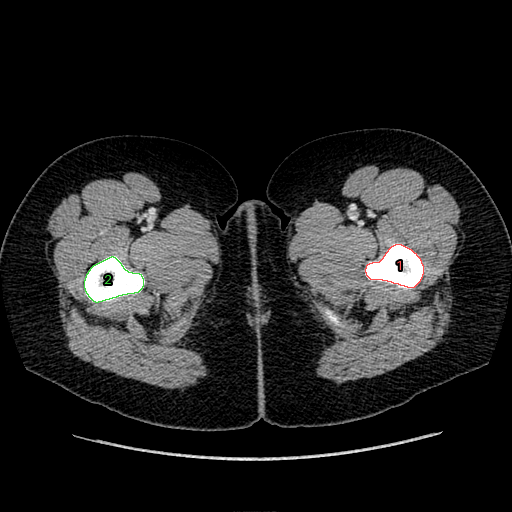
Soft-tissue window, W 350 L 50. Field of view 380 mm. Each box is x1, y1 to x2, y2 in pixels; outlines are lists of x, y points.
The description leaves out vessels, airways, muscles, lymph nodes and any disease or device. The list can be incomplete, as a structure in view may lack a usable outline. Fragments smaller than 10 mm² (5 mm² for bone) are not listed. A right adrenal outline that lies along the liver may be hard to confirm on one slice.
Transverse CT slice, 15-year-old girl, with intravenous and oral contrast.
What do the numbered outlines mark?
1: left proximal femur
2: right proximal femur
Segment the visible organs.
Right proximal femur: x1=84 y1=256 x2=143 y2=302. Left proximal femur at x1=365 y1=244 x2=423 y2=287. Skin surface: outline [370, 128, 408, 130, 447, 147, 480, 180, 510, 232, 510, 293, 493, 349, 480, 367, 429, 389, 398, 407, 365, 419, 324, 427, 283, 427, 260, 421, 228, 431, 190, 431, 143, 423, 81, 399, 27, 367, 16, 344, 2, 297, 1, 238, 30, 187, 58, 157, 76, 146, 109, 136, 171, 138, 208, 153, 229, 173, 242, 198, 257, 199, 266, 192, 281, 162, 300, 146, 331, 134].